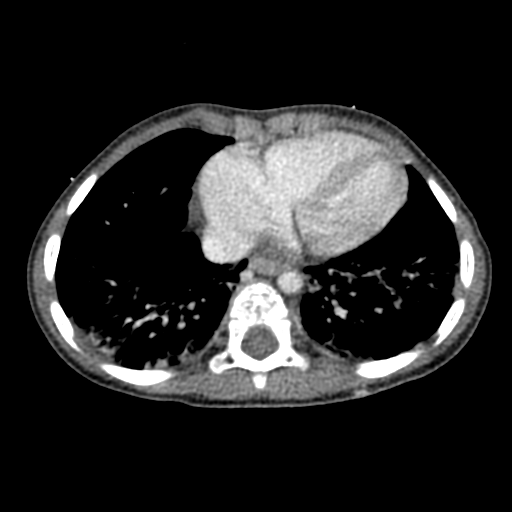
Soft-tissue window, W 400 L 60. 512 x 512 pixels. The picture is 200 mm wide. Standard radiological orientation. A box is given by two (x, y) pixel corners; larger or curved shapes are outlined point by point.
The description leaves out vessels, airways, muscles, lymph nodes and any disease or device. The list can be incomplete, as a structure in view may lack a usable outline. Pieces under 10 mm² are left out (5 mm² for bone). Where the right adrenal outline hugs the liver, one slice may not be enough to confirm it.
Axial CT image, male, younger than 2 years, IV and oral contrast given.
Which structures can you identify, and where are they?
Spinal canal: (243, 326)-(274, 359)
Right lung: outline (181, 129) (199, 130) (230, 139) (197, 171) (190, 186) (185, 206) (187, 216) (181, 231) (197, 239) (201, 254) (207, 261) (226, 265) (236, 276) (226, 282) (229, 291) (227, 305) (202, 344) (198, 346) (190, 340) (176, 351) (167, 350) (162, 355) (146, 359) (141, 366) (133, 367) (124, 363) (121, 353) (126, 335) (142, 327) (149, 338) (155, 337) (159, 329) (163, 330) (169, 324) (169, 309) (161, 309) (166, 303) (147, 302) (140, 316) (126, 316) (122, 326) (128, 328) (123, 333) (110, 335) (94, 326) (82, 327) (65, 312) (60, 302) (56, 265) (68, 223) (95, 184) (139, 147) with a hole (192, 300) (196, 306) (190, 314) (198, 317) (190, 317) (187, 325) (176, 331) (177, 307); 39.3 cm²
Left lung: outline (410, 167) (422, 178) (453, 227) (458, 256) (451, 269) (445, 268) (452, 280) (449, 289) (451, 301) (445, 314) (428, 336) (386, 357) (356, 354) (332, 337) (316, 339) (302, 321) (302, 300) (308, 294) (326, 290) (323, 299) (329, 303) (331, 313) (346, 320) (349, 310) (339, 297) (342, 294) (353, 297) (356, 280) (373, 278) (393, 297) (392, 304) (396, 308) (400, 305) (402, 298) (398, 290) (387, 283) (383, 266) (364, 269) (359, 262) (341, 264) (336, 260) (380, 234) (405, 205) with a hole (404, 268) (417, 270) (419, 277) (414, 282) (403, 278) (400, 273); 22.0 cm²
Heart: outline (321, 129) (341, 130) (370, 138) (396, 154) (405, 169) (407, 193) (391, 219) (360, 244) (332, 256) (307, 257) (262, 242) (235, 261) (219, 263) (208, 259) (202, 251) (206, 216) (198, 196) (198, 178) (206, 162) (221, 149) (237, 142) (268, 147) (283, 138); 33.4 cm²
Esophagus: (248, 255)-(274, 276)
Bones: (44, 234)-(59, 280); (50, 302)-(77, 349); outline (93, 174) (95, 175) (95, 180) (91, 187) (76, 208) (71, 213) (67, 213) (68, 205) (72, 197) (78, 188); outline (105, 364) (131, 370) (162, 370) (168, 372) (170, 375) (163, 381) (154, 384) (138, 385) (113, 376) (102, 367); outline (257, 283) (271, 287) (281, 298) (287, 310) (284, 318) (290, 323) (290, 347) (306, 365) (303, 368) (295, 365) (279, 365) (266, 371) (253, 371) (233, 366) (217, 373) (210, 367) (210, 362) (228, 349) (230, 337) (228, 325) (232, 319) (230, 312) (233, 302) (244, 288) with a hole (256, 323) (269, 326) (279, 342) (278, 349) (260, 361) (251, 358) (240, 349) (247, 328); (253, 374)-(265, 388); outline (410, 352) (418, 353) (408, 364) (384, 376) (365, 377) (357, 372) (361, 364) (379, 360) (386, 360) (400, 354); outline (431, 179) (442, 190) (451, 202) (456, 213) (455, 221) (453, 221) (449, 217) (431, 189) (429, 184) (429, 180); (436, 299)-(464, 343); (460, 240)-(474, 287)
Skin surface: outline (309, 103) (358, 108) (394, 124) (447, 180) (472, 215) (489, 253) (491, 286) (483, 314) (463, 347) (437, 369) (412, 381) (357, 399) (304, 407) (207, 408) (145, 399) (99, 385) (69, 366) (51, 346) (36, 320) (28, 294) (27, 267) (42, 223) (72, 182) (126, 131) (162, 112) (193, 104) (268, 108)